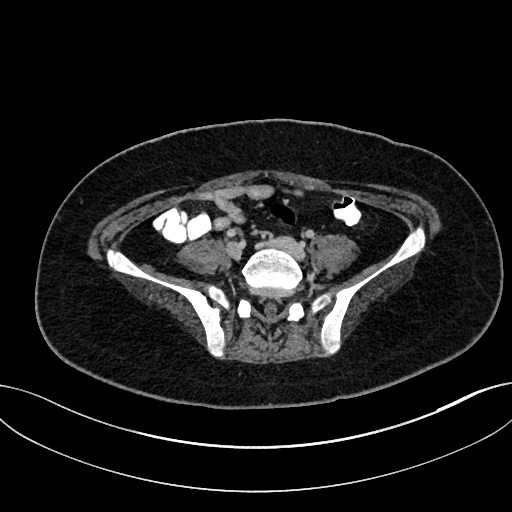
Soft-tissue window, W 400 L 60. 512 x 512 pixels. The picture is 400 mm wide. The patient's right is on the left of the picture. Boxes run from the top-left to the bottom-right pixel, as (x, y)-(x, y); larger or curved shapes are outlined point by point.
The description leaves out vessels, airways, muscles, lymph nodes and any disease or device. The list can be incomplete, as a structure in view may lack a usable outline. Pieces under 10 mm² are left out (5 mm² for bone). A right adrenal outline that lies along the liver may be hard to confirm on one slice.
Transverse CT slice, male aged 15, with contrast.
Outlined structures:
- Small intestine: outline (260, 184) (273, 186) (273, 194) (267, 198) (253, 200) (244, 193) (232, 200) (233, 204) (245, 214) (246, 221) (242, 224) (233, 221) (228, 227) (220, 231) (211, 229) (194, 239) (186, 239) (181, 242) (167, 239) (153, 225) (156, 217) (173, 207) (186, 211) (189, 219) (205, 212) (213, 221) (217, 217) (228, 214) (221, 210) (213, 200) (194, 200) (189, 196) (227, 187); (282, 188)-(304, 196); about 19.4 cm² on this slice
- Large intestine: (268, 202)-(297, 227); (330, 194)-(361, 225); about 7.0 cm² on this slice
- Skeleton: outline (110, 250) (115, 254) (117, 252) (121, 254) (137, 268) (153, 278) (175, 286) (198, 291) (204, 296) (208, 305) (211, 308) (216, 308) (218, 310) (219, 326) (223, 332) (223, 344) (220, 348) (221, 355) (215, 355) (212, 353) (208, 345) (204, 325) (191, 302) (183, 294) (151, 279) (119, 271) (109, 263) (108, 252); outline (212, 286) (222, 292) (227, 302) (227, 307) (225, 307) (210, 295) (209, 289); (238, 300)-(250, 317); (242, 249)-(301, 289); (288, 303)-(303, 320); outline (323, 295) (326, 295) (328, 297) (327, 303) (314, 311) (312, 308) (313, 303); outline (418, 229) (423, 232) (424, 240) (416, 251) (412, 255) (383, 269) (355, 291) (349, 300) (341, 321) (339, 340) (337, 342) (339, 346) (333, 352) (324, 347) (322, 341) (322, 328) (326, 316) (335, 305) (337, 293) (359, 283) (382, 268) (395, 256) (409, 236)
- Outer skin contour: outline (272, 118) (327, 122) (378, 134) (427, 150) (463, 176) (491, 218) (503, 266) (499, 303) (482, 335) (448, 363) (390, 387) (327, 403) (271, 409) (211, 409) (160, 401) (99, 381) (63, 362) (42, 335) (36, 318) (34, 294) (44, 239) (56, 212) (72, 189) (105, 160) (153, 138) (187, 128)